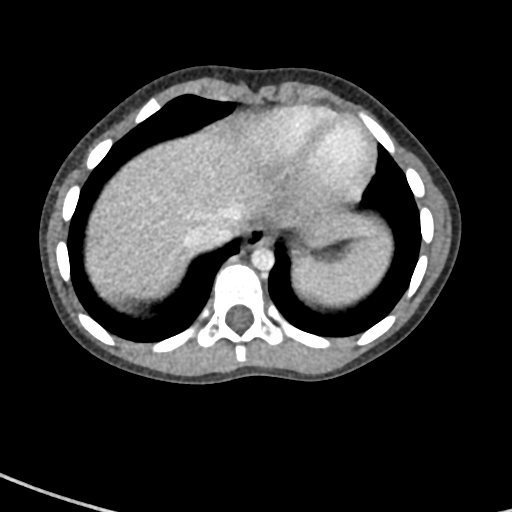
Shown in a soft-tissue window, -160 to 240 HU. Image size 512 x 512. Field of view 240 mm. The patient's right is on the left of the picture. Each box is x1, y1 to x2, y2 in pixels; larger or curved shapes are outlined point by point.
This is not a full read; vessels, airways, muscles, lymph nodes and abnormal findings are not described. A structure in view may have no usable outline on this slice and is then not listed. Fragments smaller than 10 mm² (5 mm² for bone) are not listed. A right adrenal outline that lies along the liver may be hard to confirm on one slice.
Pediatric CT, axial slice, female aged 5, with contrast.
On this slice:
Right lung: outline [186, 95, 228, 102, 232, 109, 226, 115, 194, 129, 156, 139, 119, 161, 89, 197, 79, 222, 81, 228, 75, 247, 77, 267, 83, 281, 101, 304, 128, 320, 140, 323, 161, 322, 174, 312, 190, 285, 194, 271, 204, 261, 224, 254, 231, 244, 236, 247, 218, 262, 205, 302, 184, 329, 162, 339, 138, 341, 106, 328, 80, 300, 70, 267, 70, 225, 84, 185, 112, 147, 169, 102]; about 18.1 cm² on this slice
Liver: outline [249, 109, 254, 112, 241, 134, 241, 143, 251, 155, 291, 175, 300, 191, 310, 200, 343, 206, 375, 217, 389, 228, 390, 234, 357, 235, 312, 247, 294, 227, 251, 227, 213, 247, 196, 251, 173, 289, 154, 305, 128, 312, 108, 304, 96, 292, 85, 259, 87, 226, 106, 185, 125, 165, 154, 146, 193, 135, 223, 118]; about 59.4 cm² on this slice
Spinal canal: x1=225 y1=304 x2=253 y2=333
Esophagus: x1=243 y1=227 x2=268 y2=250
Heart: outline [294, 104, 326, 106, 341, 111, 358, 120, 371, 133, 375, 143, 375, 164, 364, 189, 355, 198, 344, 202, 314, 200, 302, 190, 294, 175, 252, 153, 246, 146, 246, 130, 257, 114, 269, 107]; about 20.3 cm² on this slice
Left lung: outline [380, 148, 403, 173, 419, 217, 419, 248, 409, 282, 393, 306, 378, 321, 360, 331, 334, 335, 331, 333, 336, 329, 334, 323, 322, 333, 301, 329, 278, 308, 268, 287, 280, 247, 287, 257, 287, 282, 291, 293, 306, 310, 322, 318, 349, 316, 359, 310, 376, 295, 392, 269, 398, 247, 396, 233, 384, 213, 365, 201, 366, 190, 378, 171]; about 15.7 cm² on this slice
Spleen: outline [372, 236, 390, 237, 393, 240, 393, 254, 381, 280, 364, 297, 343, 307, 323, 308, 308, 303, 296, 293, 291, 280, 292, 263, 296, 258, 309, 256, 321, 262, 336, 262, 348, 252, 353, 242]; about 10.7 cm² on this slice
Skeleton: x1=56 y1=242 x2=69 y2=280; x1=62 y1=186 x2=79 y2=220; x1=79 y1=314 x2=113 y2=344; x1=87 y1=140 x2=111 y2=168; x1=136 y1=99 x2=159 y2=122; x1=153 y1=329 x2=193 y2=352; outline [236, 265, 248, 268, 257, 277, 261, 289, 263, 313, 280, 330, 282, 335, 280, 342, 271, 344, 263, 338, 255, 336, 247, 341, 233, 341, 227, 337, 220, 337, 206, 347, 199, 344, 198, 334, 208, 324, 215, 312, 217, 278, 225, 268] with a hole [236, 303, 246, 305, 254, 315, 253, 324, 241, 337, 232, 331, 224, 321, 226, 311]; x1=236 y1=346 x2=245 y2=361; outline [271, 306, 274, 307, 279, 317, 287, 324, 303, 332, 323, 338, 329, 344, 323, 348, 311, 347, 287, 335, 281, 322, 269, 314, 268, 310]; x1=358 y1=316 x2=394 y2=344; outline [360, 114, 363, 114, 372, 119, 387, 134, 393, 145, 394, 149, 392, 152, 389, 151, 375, 137, 365, 124]; x1=406 y1=169 x2=424 y2=196; x1=408 y1=256 x2=427 y2=296; x1=420 y1=208 x2=433 y2=242
Outer skin contour: outline [207, 65, 308, 68, 355, 84, 385, 106, 416, 137, 453, 190, 460, 214, 460, 240, 443, 287, 423, 318, 402, 340, 356, 369, 320, 380, 252, 376, 194, 384, 153, 379, 116, 367, 88, 351, 70, 334, 52, 303, 40, 259, 39, 230, 46, 196, 62, 163, 104, 116, 135, 91, 172, 72]